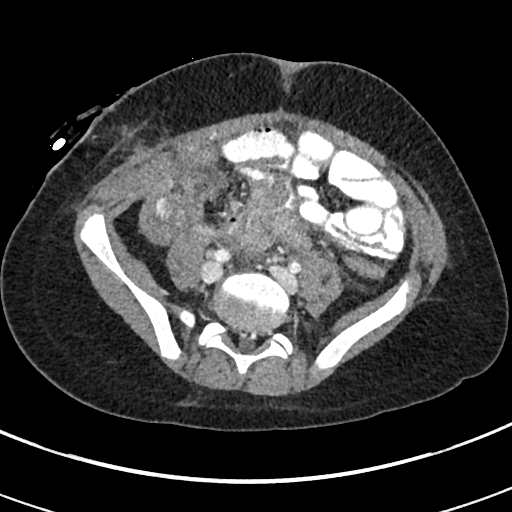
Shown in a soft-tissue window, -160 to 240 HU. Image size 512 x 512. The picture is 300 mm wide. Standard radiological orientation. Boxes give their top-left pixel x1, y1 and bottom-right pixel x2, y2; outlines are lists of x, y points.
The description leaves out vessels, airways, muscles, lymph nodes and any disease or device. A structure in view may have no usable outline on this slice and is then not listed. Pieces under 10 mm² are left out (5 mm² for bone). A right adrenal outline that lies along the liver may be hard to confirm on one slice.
Axial CT image, 7 y, boy, contrast given.
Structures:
- Small bowel: outline [264, 126, 277, 128, 292, 143, 302, 130, 316, 132, 363, 158, 387, 178, 399, 197, 406, 221, 403, 250, 393, 266, 357, 251, 303, 250, 285, 243, 274, 245, 261, 257, 242, 261, 230, 249, 210, 249, 191, 236, 178, 236, 167, 245, 156, 246, 140, 234, 137, 219, 142, 203, 168, 174, 204, 148] with a hole [221, 158, 232, 163, 237, 172, 248, 180, 249, 194, 244, 202, 235, 198, 226, 201, 222, 212, 206, 213, 205, 203, 222, 196, 229, 185, 229, 174, 217, 167] with a hole [326, 169, 329, 183, 362, 203, 339, 212, 324, 207, 316, 188, 303, 180, 316, 179]
- Large bowel: outline [344, 252, 353, 252, 365, 256, 385, 267, 389, 273, 386, 278, 381, 281, 366, 279, 352, 271, 345, 265, 342, 258, 342, 254]
- Bone: outline [94, 214, 103, 217, 111, 250, 125, 276, 138, 288, 156, 300, 165, 310, 171, 333, 180, 351, 176, 358, 172, 359, 162, 355, 153, 324, 143, 306, 129, 286, 81, 238, 80, 234, 85, 223]; x1=181 y1=311 x2=193 y2=326; outline [210, 323, 218, 323, 224, 328, 224, 330, 218, 335, 221, 338, 221, 341, 235, 354, 256, 356, 270, 346, 270, 343, 275, 334, 281, 334, 286, 337, 291, 344, 292, 350, 285, 358, 278, 355, 270, 355, 256, 359, 247, 367, 244, 373, 241, 373, 238, 370, 235, 359, 226, 351, 218, 347, 208, 347, 205, 344, 201, 344, 199, 342, 204, 328]; outline [242, 274, 260, 274, 277, 283, 287, 296, 287, 308, 283, 312, 277, 310, 273, 312, 271, 307, 260, 307, 252, 300, 244, 300, 224, 290, 223, 284, 229, 277]; outline [404, 283, 407, 283, 408, 290, 405, 293, 405, 305, 399, 313, 357, 339, 334, 365, 325, 368, 321, 368, 318, 365, 316, 362, 318, 356, 338, 335, 385, 305]
- Body surface (skin): outline [234, 52, 298, 62, 333, 61, 356, 66, 396, 89, 432, 127, 455, 161, 479, 208, 510, 295, 510, 330, 497, 357, 483, 372, 434, 399, 352, 425, 297, 432, 226, 434, 130, 421, 97, 411, 62, 392, 25, 357, 1, 315, 1, 251, 58, 156, 88, 130, 93, 117, 101, 116, 119, 95, 130, 88, 182, 64]